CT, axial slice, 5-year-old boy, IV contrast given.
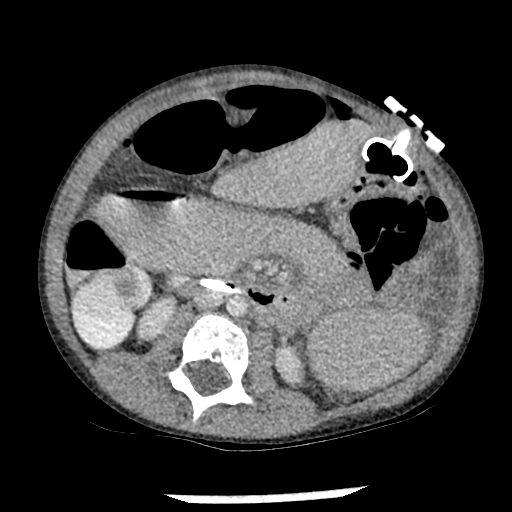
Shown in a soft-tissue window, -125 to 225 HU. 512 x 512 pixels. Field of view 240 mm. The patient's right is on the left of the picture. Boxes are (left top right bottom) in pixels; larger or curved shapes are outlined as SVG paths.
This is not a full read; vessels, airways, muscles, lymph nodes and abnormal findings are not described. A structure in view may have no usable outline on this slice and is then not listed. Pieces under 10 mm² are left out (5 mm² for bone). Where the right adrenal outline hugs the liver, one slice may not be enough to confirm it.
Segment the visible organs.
- Large intestine: outline M129 186L189 190L229 204L297 220L323 231L368 286L370 305L404 310L426 323L431 332L427 351L411 370L384 386L359 393L327 390L312 370L307 344L314 325L333 308L308 290L304 272L296 262L270 251L256 253L225 273L150 271L152 285L148 299L135 315L126 336L107 350L90 348L79 337L73 322L65 274L66 245L74 224L100 194Z; outline M249 83L311 90L323 97L327 113L314 129L285 145L259 154L228 156L208 173L199 176L177 175L151 167L141 163L120 145L138 124L166 107L196 97L220 95L234 86Z
- Right kidney: outline M162 296H169L174 299L175 305L173 311L165 325L156 336L151 339L141 341L135 335L138 321L147 307Z
- Small intestine: (163 275 187 290); (274 288 331 333); (332 111 351 119); outline M425 177L431 180L452 217L461 250L455 310L447 331L434 349L431 348L432 330L423 317L408 309L375 301L370 286L344 255L332 231V220L343 208L375 195L411 198Z
- Duodenum: outline M204 277L244 282L271 290L275 294L278 303V313L275 321L269 326L262 327L257 322L250 304L243 297L233 293L211 291L185 298L174 291L178 285L188 280Z
- Liver: outline M352 120L367 123L381 132L364 138L357 145L358 157L353 176L334 193L292 207L241 203L211 193L213 183L226 170L293 144L324 124Z
- Left kidney: (275 346 304 387)
- Stomach: outline M377 135L393 138L407 151L420 177L416 191L411 195L369 193L336 211H329L325 205L326 201L343 191L356 176L363 142Z
- Skeleton: outline M209 314L227 319L244 334L248 362L240 381L244 392L255 405L241 401L235 404L218 402L208 406L194 419L191 400L183 391L172 385L169 374L182 364V347L189 330L199 319Z with a hole M206 357L213 361L221 360L232 379V384L228 388L211 396H201L180 369L187 361Z
- Outer skin contour: outline M234 64L284 68L384 105L450 164L469 196L479 224L484 256L477 319L466 348L450 375L425 402L403 415L362 429L284 445H238L179 439L138 424L102 401L72 371L50 335L38 290L40 239L54 193L76 154L110 115L142 92L182 74Z